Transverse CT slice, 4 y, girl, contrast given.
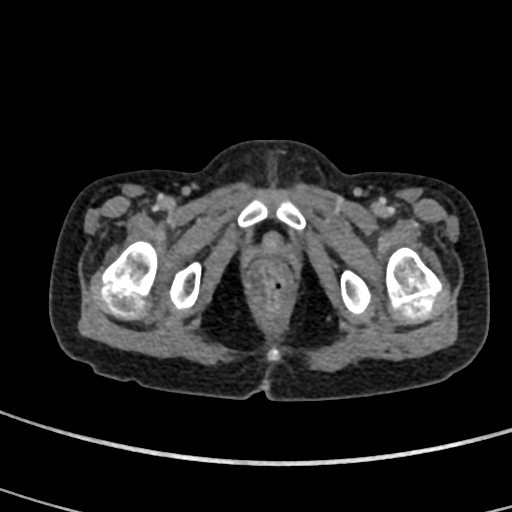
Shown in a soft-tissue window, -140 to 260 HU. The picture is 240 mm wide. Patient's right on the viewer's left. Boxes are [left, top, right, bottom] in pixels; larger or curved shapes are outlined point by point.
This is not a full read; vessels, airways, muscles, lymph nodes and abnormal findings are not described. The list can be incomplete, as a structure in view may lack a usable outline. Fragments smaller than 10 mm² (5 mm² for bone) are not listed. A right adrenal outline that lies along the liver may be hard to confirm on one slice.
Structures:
Right proximal femur: outline 141,241 148,243 156,255 156,269 148,292 148,304 135,315 121,315 110,310 105,304 101,292 102,278 128,247
Rectum: [245, 258, 292, 301]
Left proximal femur: outline 403,248 410,249 435,276 440,285 434,307 425,315 414,319 405,319 396,312 386,284 386,269 390,257
Other bones: [102, 304, 110, 313]; [170, 262, 200, 308]; [238, 201, 267, 226]; outline 287,202 290,203 303,217 305,225 301,229 298,229 290,225 278,217 278,209 283,203; [341, 271, 370, 313]; [390, 306, 400, 319]
Outer skin contour: outline 258,139 283,139 306,144 353,172 402,172 435,178 453,186 468,200 477,216 486,249 490,316 483,345 465,367 432,385 371,398 331,401 277,401 263,397 219,399 158,391 111,379 76,361 62,349 50,322 49,283 58,235 76,197 88,185 106,176 150,169 192,170 235,144